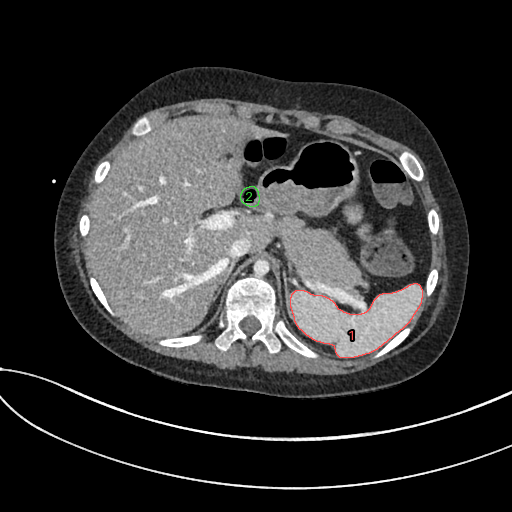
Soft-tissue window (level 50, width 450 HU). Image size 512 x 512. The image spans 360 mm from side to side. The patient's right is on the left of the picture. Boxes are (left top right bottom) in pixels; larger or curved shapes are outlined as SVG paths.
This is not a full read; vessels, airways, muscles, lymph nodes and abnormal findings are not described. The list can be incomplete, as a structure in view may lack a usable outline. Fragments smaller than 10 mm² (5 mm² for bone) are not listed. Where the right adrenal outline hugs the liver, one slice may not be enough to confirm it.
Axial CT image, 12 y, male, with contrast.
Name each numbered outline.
1: spleen
2: duodenum
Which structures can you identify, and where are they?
- Spinal canal: (239 316 260 334)
- Liver: outline M196 115L229 118L288 134L248 139L241 153L243 181L239 195L228 203L205 209L198 217V226L209 231L228 230L243 216L262 218L275 225L277 230L262 250L252 254L249 252L252 243L247 237L234 240L229 246V266L201 321L188 331L164 338L130 327L108 303L88 266L90 209L97 189L104 183L122 150L171 120Z
- Spleen: outline M413 283L420 285L422 298L410 321L377 349L354 357H339L333 345L306 335L296 325L290 307L291 294L295 290H304L329 298L344 312L360 314L370 307L379 294L395 292Z
- Stomach: outline M317 139L336 140L351 151L360 172L356 194L347 197L323 216L309 215L301 210L292 214H275L255 209L261 201L258 186L263 171L275 164H288L305 143Z
- Pancreas: outline M281 216H297L310 227L326 228L341 241L361 270V280L355 287L363 299L354 297L341 287L322 281H309L299 275L278 236L279 229L274 219Z
- Duodenum: (240 186 259 206)
- Small intestine: outline M353 197L361 198L365 209V216L374 225L373 232L362 241L358 238L356 234V228L352 225L347 224L344 221L340 210L341 205L346 200Z; (384 215 397 227)
- Large intestine: (243 136 288 168); (360 229 416 277); (369 158 413 209)
- Right adrenal gland: outline M235 260L237 261L233 266L229 276L226 279L216 299L213 301V298Z
- Left adrenal gland: outline M283 271H285L286 277L287 305L292 319L286 307Z
- Bones: (80 216 89 234); outline M92 279H94L100 287L107 305L109 307L108 309L94 292L90 282Z; (96 162 109 181); (134 119 149 134); (161 336 199 347); outline M247 278H257L267 283L273 291L274 315L272 331L279 341L277 351L271 352L264 342L253 338L262 325L252 313L245 315L238 322V327L245 335L244 337L233 340L224 350L216 344L218 338L228 328V292L235 283Z; outline M279 322H281L284 325L288 332L294 338L309 349L314 354V356L308 357L291 348L275 329L276 325Z; outline M405 329L409 331L407 335L397 345L379 355V353L400 332Z; outline M404 153H408L417 161L422 171L420 179L414 178L404 168L400 160V157Z; (426 270 437 293); (428 211 439 232)
- Skin surface: outline M198 66L235 68L290 82H331L367 88L408 108L428 129L445 160L463 206L469 257L463 300L453 333L441 354L423 371L403 383L376 391L320 399H286L251 391L189 385L161 377L123 361L78 322L62 292L54 253L56 214L64 185L90 142L130 99L168 74Z